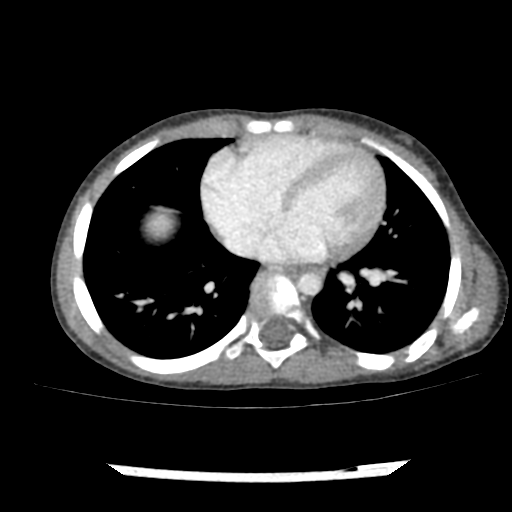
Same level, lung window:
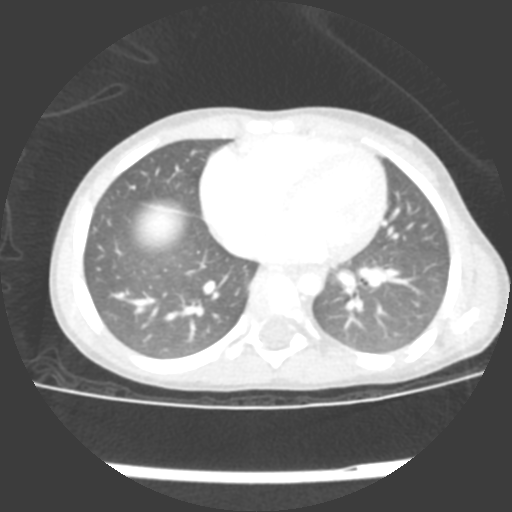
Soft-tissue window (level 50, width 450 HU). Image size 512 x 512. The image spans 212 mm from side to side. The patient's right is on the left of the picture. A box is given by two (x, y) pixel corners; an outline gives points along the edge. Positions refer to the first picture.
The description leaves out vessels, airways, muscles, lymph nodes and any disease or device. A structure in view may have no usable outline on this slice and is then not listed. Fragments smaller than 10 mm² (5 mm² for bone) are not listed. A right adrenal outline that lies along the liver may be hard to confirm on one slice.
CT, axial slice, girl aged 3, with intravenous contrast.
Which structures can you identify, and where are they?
The spinal canal is at outline (273, 316) (282, 317) (286, 321) (290, 329) (289, 341) (285, 345) (280, 347) (266, 346) (261, 341) (259, 336) (259, 332) (263, 325) (267, 320). Right lung: outline (208, 138) (228, 141) (209, 156) (201, 173) (198, 201) (201, 218) (211, 235) (228, 252) (255, 262) (257, 269) (248, 286) (243, 312) (222, 337) (188, 355) (151, 357) (116, 338) (96, 309) (84, 277) (84, 249) (91, 220) (109, 185) (141, 158) (178, 140) with a hole (153, 203) (169, 205) (182, 212) (182, 226) (177, 236) (161, 247) (145, 245) (137, 233) (139, 218) with a hole (210, 280) (215, 284) (215, 297) (203, 290) with a hole (192, 304) (203, 308) (200, 316) (179, 313); (148, 218)-(157, 227). The left lung is at outline (384, 159) (393, 163) (419, 189) (435, 211) (447, 240) (449, 266) (439, 306) (425, 328) (409, 342) (394, 349) (368, 351) (325, 331) (316, 320) (312, 305) (330, 277) (331, 282) (336, 282) (341, 293) (348, 297) (343, 306) (347, 313) (343, 325) (345, 332) (351, 324) (364, 328) (354, 314) (364, 310) (362, 289) (368, 288) (373, 292) (388, 282) (407, 286) (417, 294) (420, 292) (410, 283) (412, 277) (399, 277) (400, 271) (393, 267) (377, 265) (374, 261) (372, 265) (364, 264) (355, 270) (348, 267) (376, 233) (400, 212) (397, 207) (388, 219) (385, 217) (388, 180) (382, 164) with a hole (377, 303) (387, 314) (380, 317) (385, 330) (375, 319). The heart is at outline (272, 133) (305, 133) (345, 140) (370, 153) (381, 167) (385, 199) (379, 224) (371, 237) (345, 259) (332, 263) (269, 263) (233, 252) (210, 229) (202, 206) (201, 183) (211, 157) (245, 138). Esophagus: (287, 264)-(312, 277). The left nipple region is at (396, 133)-(413, 144). Liver: outline (152, 211) (172, 214) (178, 220) (178, 228) (175, 235) (169, 241) (160, 245) (154, 245) (147, 242) (142, 237) (141, 234) (141, 221) (145, 215). The bones are at outline (87, 202) (91, 206) (91, 214) (87, 227) (83, 250) (78, 259) (75, 256) (73, 249) (73, 231) (76, 219) (83, 206); outline (75, 276) (77, 276) (85, 285) (95, 311) (100, 320) (101, 327) (98, 332) (91, 328) (77, 306) (73, 291) (73, 279); outline (154, 140) (157, 140) (157, 142) (150, 150) (126, 168) (115, 174) (114, 173) (116, 166) (129, 153); outline (243, 316) (246, 317) (245, 330) (230, 341) (223, 348) (216, 359) (194, 369) (178, 373) (160, 374) (142, 369) (131, 359) (132, 356) (138, 356) (157, 360) (170, 360) (196, 354) (222, 339) (237, 325); outline (253, 321) (258, 325) (258, 339) (262, 344) (261, 348) (263, 350) (271, 352) (287, 349) (290, 346) (290, 342) (293, 337) (296, 334) (300, 334) (303, 336) (305, 338) (306, 344) (302, 348) (283, 359) (277, 367) (274, 367) (269, 361) (263, 358) (253, 344) (246, 341) (243, 341) (241, 343) (241, 349) (235, 357) (228, 357) (226, 351) (244, 339) (250, 332); (247, 121)-(271, 133); outline (276, 275) (284, 276) (287, 278) (296, 289) (299, 303) (295, 307) (301, 314) (299, 320) (297, 320) (294, 317) (286, 317) (280, 312) (276, 312) (272, 308) (271, 300) (269, 298) (269, 292) (271, 288) (268, 285) (268, 281); (274, 121)-(292, 132); (357, 353)-(393, 370); outline (363, 139) (370, 140) (380, 146) (385, 147) (408, 163) (428, 181) (439, 196) (445, 208) (449, 226) (444, 222) (434, 205) (421, 188) (390, 157) (372, 145) (363, 141); (406, 329)-(436, 361); outline (457, 254) (459, 256) (461, 269) (460, 287) (451, 313) (448, 316) (444, 317) (443, 305) (448, 287) (450, 266) (453, 257); (452, 308)-(478, 332). The skin surface is at outline (217, 108) (346, 110) (385, 122) (420, 142) (443, 167) (470, 217) (510, 275) (507, 299) (510, 305) (491, 339) (473, 354) (412, 379) (308, 390) (208, 391) (163, 387) (122, 375) (81, 350) (56, 315) (50, 283) (56, 240) (74, 196) (94, 168) (133, 136) (167, 118).